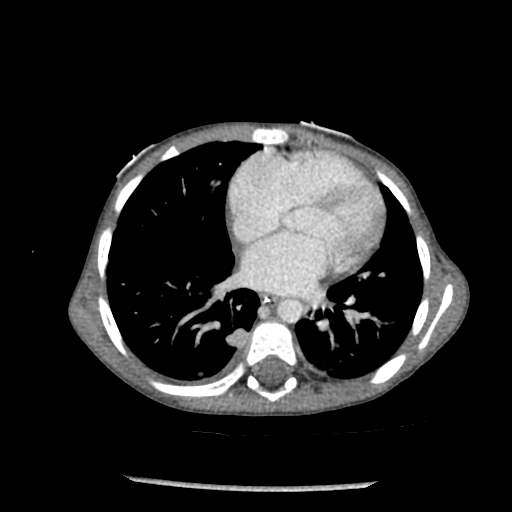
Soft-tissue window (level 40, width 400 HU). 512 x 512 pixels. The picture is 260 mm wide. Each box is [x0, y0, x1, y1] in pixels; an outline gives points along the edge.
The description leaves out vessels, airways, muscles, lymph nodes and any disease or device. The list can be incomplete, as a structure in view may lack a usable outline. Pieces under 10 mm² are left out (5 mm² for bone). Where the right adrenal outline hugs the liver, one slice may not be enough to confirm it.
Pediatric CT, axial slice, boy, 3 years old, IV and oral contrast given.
Outlined structures:
- Vertebral canal: [256, 356, 286, 387]
- Right lung: outline 232,140 253,142 261,148 238,166 229,181 226,225 235,264 231,273 213,287 205,307 221,300 227,292 248,288 259,297 257,318 248,331 238,328 226,337 235,351 219,372 190,381 168,378 147,367 131,352 116,324 106,292 105,271 112,233 124,204 155,165 206,142 with a hole 212,321 217,321 219,326 202,332 200,326
- Left lung: outline 381,186 386,187 401,205 415,236 423,278 421,298 405,338 387,360 358,377 332,377 306,358 294,328 303,318 314,320 318,310 334,311 335,304 326,295 332,285 354,274 359,280 370,275 368,270 361,268 379,248 386,226 387,210 with a hole 352,294 356,298 353,308 369,311 383,322 378,327 371,320 361,320 356,325 357,342 342,311 346,307 343,302 with a hole 324,317 330,322 338,344 333,349 328,334 315,325
- Heart: outline 274,145 322,147 353,159 374,179 385,208 383,231 370,257 343,279 301,296 269,292 248,283 238,271 226,222 226,193 235,171 251,155
- Esophagus: [260, 293, 278, 307]
- Bone: [98, 231, 110, 274]; outline 101,300 109,308 119,333 119,340 124,350 123,352 120,351 112,341 104,325 99,307 99,303; outline 138,177 140,179 138,183 124,201 121,207 117,209 115,205 120,192 132,180; outline 240,365 242,368 241,374 223,392 217,395 179,395 163,391 157,387 158,384 171,386 199,386 211,384 232,374; [162, 147, 177, 159]; [247, 323, 295, 364]; [248, 376, 258, 388]; [253, 129, 287, 143]; outline 290,378 295,379 294,387 276,399 271,400 261,394 261,392 274,394 284,391 286,389 285,384; outline 399,356 403,356 404,358 399,368 386,380 374,383 372,381 379,370 390,360; outline 379,173 388,178 402,193 407,201 409,208 408,210 400,202 391,189 382,181 378,175; [413, 301, 428, 333]; [417, 238, 429, 277]; outline 448,285 451,286 452,290 451,300 437,319 426,344 421,348 419,345 436,317 442,303 444,292
- Body surface (skin): outline 225,122 306,122 337,130 385,157 411,185 435,237 463,274 468,288 468,304 450,339 420,368 389,391 364,403 309,415 193,413 164,405 131,387 107,368 77,334 70,320 70,300 98,220 122,169 137,154 166,138 192,128